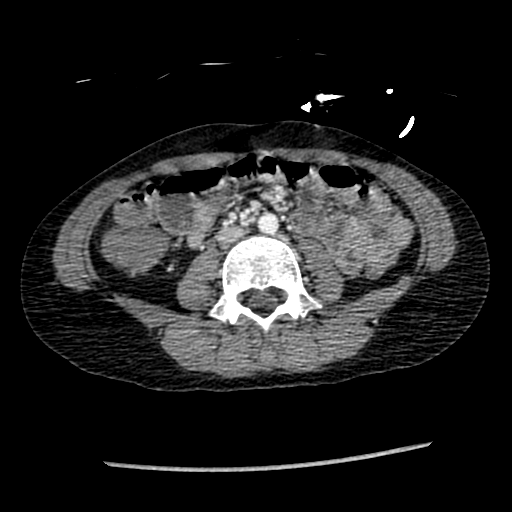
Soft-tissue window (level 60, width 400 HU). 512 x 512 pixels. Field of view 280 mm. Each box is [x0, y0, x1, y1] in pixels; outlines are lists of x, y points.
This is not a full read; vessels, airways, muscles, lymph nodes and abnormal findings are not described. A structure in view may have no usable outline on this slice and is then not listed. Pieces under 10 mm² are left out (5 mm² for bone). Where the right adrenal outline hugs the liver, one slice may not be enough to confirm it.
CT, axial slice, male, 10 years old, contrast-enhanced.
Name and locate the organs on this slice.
- Small intestine: outline 249,152 305,162 343,163 382,182 389,189 390,199 415,226 411,241 402,249 387,246 370,248 361,269 356,274 347,274 336,265 321,243 292,232 291,214 299,197 278,183 250,181 233,184 214,201 215,217 195,249 182,246 154,215 152,177 216,166; about 46.6 cm² on this slice
- Large intestine: outline 146,179 152,184 155,223 168,236 169,247 160,261 149,271 142,275 130,276 118,270 103,256 99,244 102,234 116,225 113,216 116,200; outline 382,247 392,248 396,250 399,255 399,259 397,263 384,275 377,279 369,279 364,275 365,256 368,251; about 15.5 cm² on this slice
- Skeleton: outline 252,237 275,239 292,251 297,258 302,285 307,294 320,305 318,309 312,309 296,318 288,313 280,314 266,328 243,313 233,324 227,318 222,320 210,314 226,294 221,274 226,257 236,245 with a hole 269,285 283,288 289,295 266,318 253,313 236,300 236,295 245,289 261,289
- Outer skin contour: outline 293,119 317,120 386,148 448,185 469,206 487,245 489,285 476,318 453,344 423,363 338,383 243,391 161,391 84,371 38,338 22,306 22,261 34,230 61,200 122,158 181,130 204,124 259,124